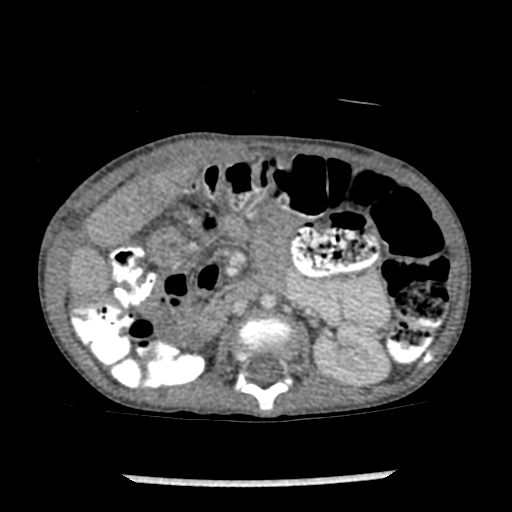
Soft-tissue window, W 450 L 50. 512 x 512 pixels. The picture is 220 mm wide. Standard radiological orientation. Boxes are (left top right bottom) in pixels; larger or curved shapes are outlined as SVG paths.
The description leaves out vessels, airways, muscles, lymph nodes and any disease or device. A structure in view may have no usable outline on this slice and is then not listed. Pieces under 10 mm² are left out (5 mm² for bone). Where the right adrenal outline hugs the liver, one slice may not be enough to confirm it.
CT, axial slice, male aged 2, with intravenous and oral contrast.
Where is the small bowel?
Outline M196 208L220 210L239 216L246 222H252L263 214L296 220L286 235L285 253L291 270L304 281H346L376 270L387 304L384 332L376 336L350 322L330 327L287 301L282 295V283L277 278L247 277L219 286L201 306L195 330L199 336L210 340L203 351L182 349L175 343L161 340L156 321L140 313L155 294L161 279L154 267L146 266L147 251L137 238L167 214Z; area 31.8 cm².
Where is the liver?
At (70 246 109 293); outline M187 166L198 167L190 182L159 214L129 238L112 247H100L90 239L85 229L89 216L115 190L141 178Z; area 11.1 cm².
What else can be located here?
- Vertebral canal: (249 353 281 383)
- Duodenum: outline M260 279L271 280L277 283L280 287L277 291H264L249 297L234 300L230 304L226 323L216 334L205 336L199 332L197 325L198 317L204 306L217 291L230 284Z; area 3.5 cm²
- Large bowel: outline M129 244L143 248V266L155 270L158 276L153 293L137 312L155 324L159 341L172 344L184 353H196L206 361L204 371L188 383L149 390L125 387L101 367L73 331L68 303L106 294L111 286L107 254Z; outline M268 150L326 153L406 180L422 193L443 233L450 282L444 318L414 362L397 366L390 362L386 353L384 342L389 306L380 278L379 259L353 277L307 279L294 270L288 254L290 234L307 220L305 218L260 212L250 220L235 211L180 198L204 164Z; area 67.1 cm²
- Left kidney: outline M345 324H350L369 334L383 349L391 364L389 375L384 380L368 383H344L330 378L318 367L314 353L316 339L321 335L335 341L337 329Z; area 6.2 cm²
- Bone: outline M240 374L243 375L246 383L253 384L262 390H266L279 382L282 383L288 378L291 380V383L288 385V388L285 391L280 392L273 399L271 408L262 409L260 407V403L255 396L236 388Z; (238 353 246 359); (240 319 289 347); (425 353 431 361)
- Body surface (skin): outline M186 132L289 136L361 146L407 164L445 199L467 244L469 299L455 346L418 389L390 403L335 417L256 419L238 415L156 413L127 407L105 397L70 364L48 328L40 303L38 258L46 229L62 203L99 168L139 146Z